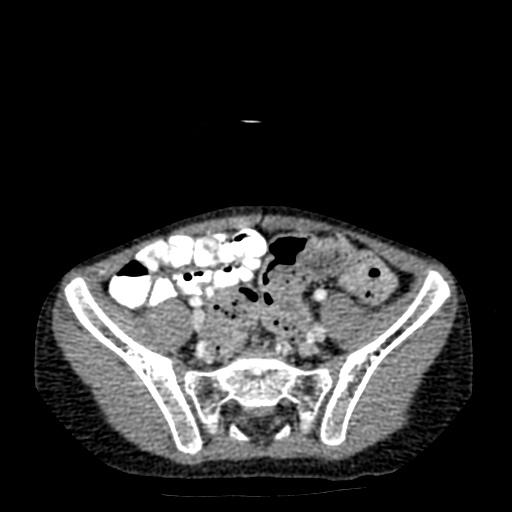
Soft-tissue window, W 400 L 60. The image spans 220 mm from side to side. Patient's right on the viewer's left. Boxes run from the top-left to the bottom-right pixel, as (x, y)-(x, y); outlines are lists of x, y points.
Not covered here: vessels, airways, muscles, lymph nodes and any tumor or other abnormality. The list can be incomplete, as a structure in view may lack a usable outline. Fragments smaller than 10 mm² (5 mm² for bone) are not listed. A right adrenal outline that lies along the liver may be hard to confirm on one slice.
Transverse CT slice, 5 y, male, with intravenous and oral contrast.
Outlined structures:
- Large intestine: outline (131, 258) (139, 260) (155, 276) (169, 279) (177, 294) (152, 307) (130, 309) (118, 304) (109, 295) (107, 284) (115, 270); outline (277, 230) (346, 236) (378, 254) (398, 277) (399, 286) (384, 303) (369, 307) (352, 299) (335, 281) (318, 281) (304, 293) (313, 320) (299, 342) (289, 343) (259, 328) (233, 359) (222, 362) (209, 352) (204, 335) (210, 299) (222, 288) (257, 278) (267, 258) (267, 238)
- Small intestine: outline (244, 228) (259, 232) (265, 241) (265, 257) (257, 274) (249, 281) (220, 287) (208, 297) (187, 295) (175, 286) (165, 271) (152, 270) (134, 255) (154, 241) (172, 234)
- Bones: outline (78, 277) (84, 281) (101, 310) (127, 336) (171, 361) (176, 382) (201, 441) (196, 452) (184, 452) (178, 448) (167, 420) (140, 377) (123, 358) (96, 338) (78, 319) (65, 293) (66, 286); outline (242, 358) (276, 359) (304, 372) (324, 368) (328, 371) (331, 385) (307, 427) (303, 427) (305, 421) (301, 412) (312, 413) (323, 391) (317, 373) (300, 374) (295, 377) (287, 393) (297, 401) (284, 396) (273, 405) (265, 406) (246, 406) (233, 397) (222, 401) (229, 392) (221, 387) (214, 376) (200, 375) (193, 382) (193, 391) (199, 408) (206, 417) (217, 412) (217, 420) (213, 423) (214, 431) (211, 431) (200, 417) (194, 400) (186, 391) (184, 377) (189, 371) (213, 372); (230, 425)-(246, 440); (276, 426)-(289, 438); outline (431, 270) (437, 272) (447, 284) (449, 295) (376, 366) (347, 421) (344, 439) (336, 445) (325, 443) (320, 434) (322, 422) (347, 357) (372, 342) (403, 315) (420, 292)
- Skin surface: outline (246, 204) (294, 206) (355, 224) (427, 252) (446, 265) (459, 282) (466, 299) (472, 334) (473, 373) (469, 393) (444, 428) (398, 467) (348, 481) (271, 478) (173, 480) (135, 475) (110, 465) (85, 446) (42, 395) (34, 371) (36, 325) (48, 292) (66, 271) (94, 254) (171, 222) (215, 208)